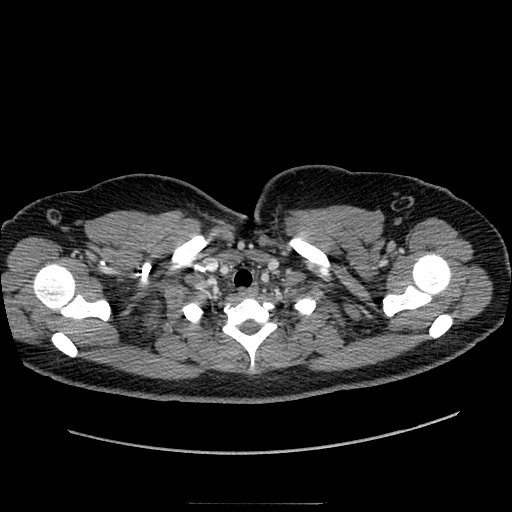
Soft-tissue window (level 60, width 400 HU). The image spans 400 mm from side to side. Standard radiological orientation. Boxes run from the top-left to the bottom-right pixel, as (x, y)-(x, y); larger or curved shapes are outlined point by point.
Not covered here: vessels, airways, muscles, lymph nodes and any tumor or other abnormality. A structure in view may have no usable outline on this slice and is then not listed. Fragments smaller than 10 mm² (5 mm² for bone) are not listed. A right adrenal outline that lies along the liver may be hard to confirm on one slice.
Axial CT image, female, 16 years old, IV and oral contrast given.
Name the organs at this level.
Spinal canal and esophagus.
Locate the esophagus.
At (239, 288)-(258, 297).
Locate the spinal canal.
At (241, 321)-(258, 334).
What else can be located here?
Bones: outline (53, 264) (65, 268) (71, 274) (75, 284) (73, 295) (63, 307) (71, 303) (79, 295) (91, 303) (104, 300) (109, 306) (109, 317) (106, 320) (96, 316) (83, 318) (67, 317) (61, 312) (60, 308) (47, 306) (37, 296) (34, 289) (34, 280) (40, 270); outline (58, 332) (61, 332) (66, 336) (75, 346) (77, 352) (74, 356) (71, 356) (63, 352) (52, 341) (53, 335); outline (195, 235) (201, 236) (206, 242) (205, 245) (198, 252) (188, 257) (182, 259) (176, 257) (175, 250) (182, 244) (189, 241); (182, 303)-(201, 322); outline (249, 298) (255, 300) (261, 306) (264, 302) (269, 302) (273, 307) (267, 310) (269, 315) (266, 321) (276, 325) (276, 328) (270, 332) (256, 348) (253, 363) (248, 351) (236, 339) (225, 333) (223, 330) (228, 323) (228, 315) (224, 311) (224, 308) (227, 305) (231, 308) (235, 307) (245, 299) with a hole (247, 318) (253, 318) (262, 325) (262, 328) (251, 336) (243, 334) (237, 328) (237, 326); outline (295, 238) (301, 238) (310, 245) (316, 247) (323, 252) (329, 264) (323, 266) (320, 263) (311, 262) (300, 254) (290, 245) (290, 242); (295, 298)-(315, 314); outline (426, 255) (438, 256) (447, 264) (450, 272) (447, 285) (440, 291) (431, 294) (431, 299) (427, 303) (413, 309) (402, 309) (390, 316) (387, 315) (383, 310) (383, 301) (388, 295) (401, 295) (410, 285) (420, 292) (423, 291) (413, 278) (413, 270) (419, 259); (429, 314)-(452, 337)
Skin surface: outline (309, 164) (417, 178) (448, 190) (482, 214) (497, 230) (510, 254) (510, 292) (496, 329) (457, 357) (403, 379) (272, 403) (199, 403) (130, 397) (68, 385) (34, 371) (25, 363) (10, 326) (0, 282) (1, 227) (23, 207) (59, 192) (82, 190) (127, 174) (147, 173) (177, 178) (229, 208) (247, 213) (271, 178) (289, 168)